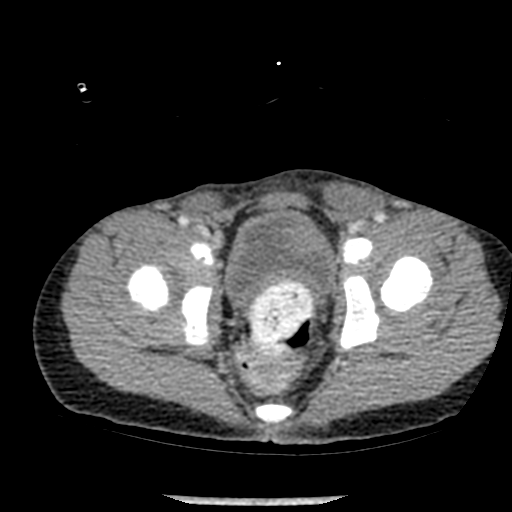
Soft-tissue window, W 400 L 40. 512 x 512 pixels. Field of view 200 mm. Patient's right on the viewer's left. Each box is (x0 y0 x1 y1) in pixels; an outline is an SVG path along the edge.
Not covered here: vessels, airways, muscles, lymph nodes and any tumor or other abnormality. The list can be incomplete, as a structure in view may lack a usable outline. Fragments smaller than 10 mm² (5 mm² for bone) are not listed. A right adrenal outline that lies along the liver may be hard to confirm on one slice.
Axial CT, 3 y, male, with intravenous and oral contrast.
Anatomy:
Right femoral head at (127 264 168 311). Urinary bladder: outline M277 210L300 212L318 227L331 247L337 265L332 289L322 294L299 277L280 274L263 282L236 307L225 290L226 267L236 233L246 219Z. The rectum is at outline M240 340L257 359L264 361L292 360L308 350L311 354L299 376L287 391L280 395L262 398L248 391L235 368L230 347Z. Large intestine at outline M283 276L303 281L313 292L316 312L313 341L304 351L293 357L265 359L257 356L245 341L241 317L248 302L264 284Z. The left femoral head is at (380 257 431 311). Other bones: (182 286 211 344); (191 243 212 264); (256 404 291 421); (340 276 379 348); (344 238 372 263). Skin surface at outline M295 169L323 170L355 178L465 220L510 244L507 299L510 307L477 383L455 412L433 425L387 437L319 446H277L204 440L127 427L72 411L55 397L42 375L34 350V312L48 274L79 236L99 220L129 206L204 184L250 180Z.